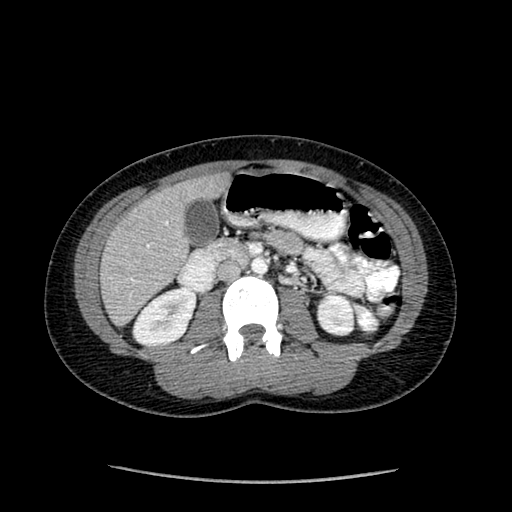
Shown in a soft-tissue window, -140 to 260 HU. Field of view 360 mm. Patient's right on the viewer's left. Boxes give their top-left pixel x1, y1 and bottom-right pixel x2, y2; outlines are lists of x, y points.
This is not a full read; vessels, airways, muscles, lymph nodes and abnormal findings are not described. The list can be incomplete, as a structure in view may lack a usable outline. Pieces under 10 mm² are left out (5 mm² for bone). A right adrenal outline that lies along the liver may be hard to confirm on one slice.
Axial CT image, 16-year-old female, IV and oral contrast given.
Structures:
- Liver: outline [225, 171, 229, 175, 218, 197, 193, 196, 182, 207, 181, 221, 188, 252, 178, 272, 131, 320, 115, 326, 102, 300, 99, 277, 102, 253, 113, 228, 126, 213, 153, 194, 184, 180]; 45.2 cm²
- Gallbladder: x1=183 y1=197 x2=218 y2=246; 7.2 cm²
- Stomach: outline [267, 171, 306, 174, 335, 185, 348, 207, 342, 235, 335, 241, 322, 243, 276, 225, 264, 224, 250, 229, 231, 226, 222, 215, 221, 203, 232, 176, 237, 172]; 34.4 cm²
- Duodenum: outline [226, 237, 237, 240, 246, 246, 250, 261, 244, 269, 235, 261, 224, 259, 217, 267, 215, 281, 209, 290, 199, 292, 178, 284, 178, 275, 195, 249, 204, 248, 214, 241]; 10.7 cm²
- Small intestine: outline [266, 228, 290, 232, 308, 245, 319, 249, 342, 243, 371, 262, 395, 264, 399, 268, 399, 278, 395, 286, 376, 303, 365, 298, 330, 291, 323, 286, 302, 258, 284, 253, 252, 235]; x1=278 y1=275 x2=299 y2=285; x1=353 y1=304 x2=378 y2=331; 25.8 cm²
- Large intestine: x1=346 y1=200 x2=395 y2=261; x1=376 y1=290 x2=401 y2=323; 12.4 cm²
- Right kidney: outline [177, 288, 187, 288, 195, 294, 195, 305, 183, 334, 176, 340, 162, 345, 146, 346, 136, 342, 132, 329, 140, 312, 159, 295]; 13.1 cm²
- Left kidney: x1=318 y1=295 x2=353 y2=334; 5.9 cm²
- Bones: x1=192 y1=347 x2=199 y2=353; outline [248, 277, 269, 284, 275, 293, 277, 298, 276, 323, 281, 336, 279, 354, 276, 356, 266, 349, 262, 340, 264, 327, 258, 323, 249, 323, 239, 329, 243, 337, 243, 350, 240, 356, 233, 361, 228, 355, 224, 341, 227, 330, 222, 304, 227, 289, 236, 281]
- Skin surface: outline [245, 134, 305, 138, 358, 155, 402, 183, 434, 221, 453, 266, 457, 292, 455, 324, 447, 349, 434, 371, 407, 394, 377, 407, 343, 413, 308, 413, 252, 403, 214, 415, 171, 417, 139, 411, 95, 392, 81, 382, 59, 357, 46, 326, 44, 289, 58, 236, 81, 201, 105, 179, 137, 160, 192, 142]